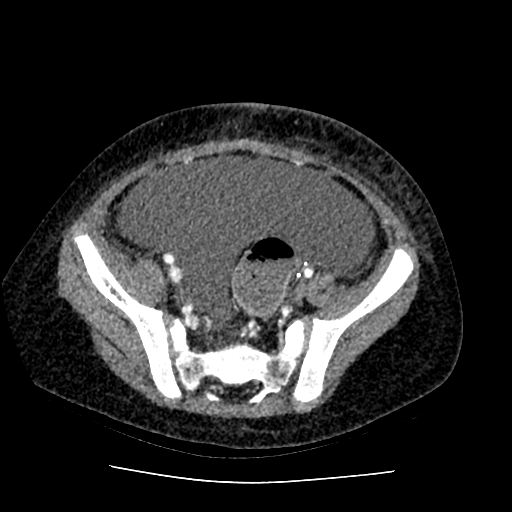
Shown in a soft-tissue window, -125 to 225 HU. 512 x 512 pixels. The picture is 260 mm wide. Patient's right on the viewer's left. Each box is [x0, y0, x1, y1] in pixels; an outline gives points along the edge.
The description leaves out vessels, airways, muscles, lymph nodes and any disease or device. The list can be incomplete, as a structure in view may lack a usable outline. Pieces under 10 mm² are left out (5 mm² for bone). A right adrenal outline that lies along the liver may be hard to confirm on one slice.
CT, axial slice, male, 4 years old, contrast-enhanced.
Outlined structures:
Large intestine: outline 267,235 276,235 288,241 295,249 298,263 286,284 281,305 272,314 260,317 246,313 237,304 232,294 231,275 247,248 254,241; 10.3 cm²
Bones: outline 80,235 87,235 110,273 130,297 162,313 171,370 179,396 168,397 158,388 135,324 91,280 75,240; outline 176,319 185,330 187,350 197,355 246,346 268,356 278,356 285,346 286,330 297,320 303,324 303,342 300,352 293,359 295,364 289,374 289,380 281,389 270,391 258,402 254,402 251,400 265,388 260,379 228,383 213,374 203,373 196,385 188,388 176,366 176,360 181,353 174,348 170,332; [208, 394, 217, 400]; outline 398,249 403,250 410,257 413,266 403,283 386,300 354,320 340,334 325,368 319,394 308,401 297,399 294,392 309,349 313,320 315,318 339,319 358,306 377,285
Skin surface: outline 222,102 278,104 339,120 384,148 418,184 443,234 455,273 462,313 462,337 457,360 446,379 434,390 385,417 330,439 289,448 233,450 179,441 125,425 56,397 34,380 22,358 1,299 1,278 60,195 81,170 113,141 139,124 167,112